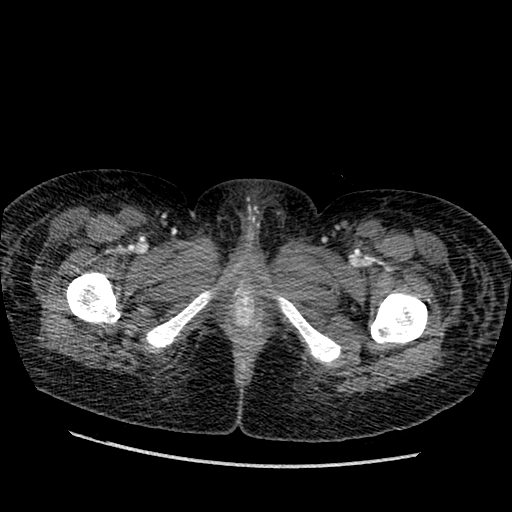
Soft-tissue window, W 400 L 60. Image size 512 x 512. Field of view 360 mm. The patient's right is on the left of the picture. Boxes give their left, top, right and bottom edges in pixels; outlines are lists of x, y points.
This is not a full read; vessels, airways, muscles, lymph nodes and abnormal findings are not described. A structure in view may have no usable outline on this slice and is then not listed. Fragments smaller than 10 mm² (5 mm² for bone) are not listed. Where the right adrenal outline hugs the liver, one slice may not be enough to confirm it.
Pediatric CT, axial slice, 12 y, girl, contrast-enhanced.
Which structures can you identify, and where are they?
Right proximal femur: outline (91, 272) (98, 272) (103, 275) (112, 288) (115, 307) (118, 312) (118, 316) (114, 321) (84, 321) (74, 315) (70, 309) (67, 298) (68, 285) (76, 278). Left proximal femur: outline (392, 293) (416, 298) (425, 305) (427, 309) (425, 324) (422, 332) (415, 339) (405, 342) (379, 342) (373, 338) (372, 327) (378, 309) (383, 300). Other bones: outline (204, 292) (207, 292) (209, 295) (206, 303) (181, 327) (170, 343) (167, 343) (164, 346) (157, 347) (149, 342) (147, 339) (147, 334) (149, 332) (175, 317); outline (279, 298) (283, 298) (288, 301) (316, 331) (339, 346) (338, 355) (328, 362) (322, 361) (318, 357) (315, 357) (311, 353) (311, 348) (305, 338) (283, 311) (282, 304). Skin surface at outline (98, 168) (157, 176) (175, 185) (192, 200) (227, 180) (262, 178) (290, 184) (320, 206) (351, 192) (393, 189) (430, 194) (463, 208) (480, 220) (511, 256) (510, 296) (495, 344) (479, 379) (463, 400) (419, 425) (376, 437) (326, 443) (271, 441) (237, 432) (202, 435) (152, 429) (109, 419) (48, 395) (37, 386) (26, 368) (1, 295) (1, 217) (8, 205) (30, 188) (62, 174).